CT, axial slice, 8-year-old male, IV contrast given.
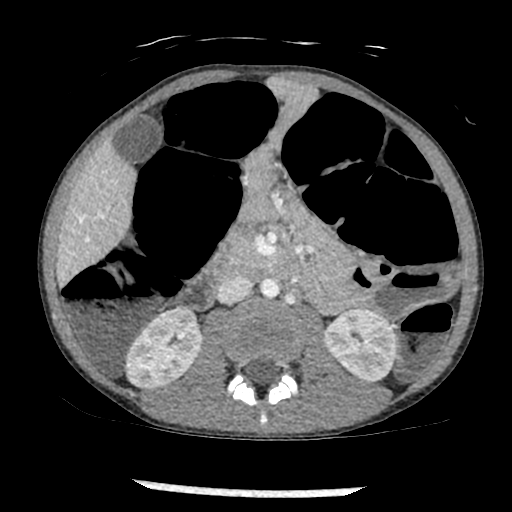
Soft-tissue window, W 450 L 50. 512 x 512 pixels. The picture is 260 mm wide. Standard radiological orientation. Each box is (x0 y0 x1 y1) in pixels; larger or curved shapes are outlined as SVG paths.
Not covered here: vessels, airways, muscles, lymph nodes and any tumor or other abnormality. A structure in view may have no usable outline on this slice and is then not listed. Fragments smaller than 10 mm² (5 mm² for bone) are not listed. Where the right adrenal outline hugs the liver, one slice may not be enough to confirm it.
On this slice:
Liver: outline M105 142L117 161L135 170L127 228L103 255L59 286L58 252L68 204L86 164Z
Large intestine: outline M240 78L267 86L275 94L279 110L266 139L241 163L244 195L239 213L209 260L133 338L125 355L122 373L115 378L108 377L94 365L76 338L64 313L60 290L116 246L134 244L130 224L136 176L164 141L161 107L165 99L202 84Z; outline M326 91L350 94L378 109L387 123L379 154L381 161L395 172L431 182L445 192L454 215L459 244L452 262L422 270L397 268L343 242L300 199L282 166L280 146L287 127Z; outline M437 302H448L454 308V318L449 334L437 356L422 374L412 381L402 383L393 373L397 354L398 323L408 312Z
Gallbladder: (109 115 161 162)
Small intestine: (122 234 131 244); outline M271 77L308 84L317 89V94L284 128L273 158V165L280 175L271 197L279 215H285L280 194V187L285 186L335 238L364 256L405 272H426L456 263L461 270V278L453 297L413 307L396 319L363 306L325 315L305 296L295 277L293 263L279 257L281 241L275 230L268 229L256 235L243 230L230 234L246 196L245 160L268 140L280 117V100L266 81Z; outline M390 127L400 130L413 141L428 162L435 178L434 181L402 173L393 169L386 163L382 153L387 132Z
Right kidney: outline M174 309L190 310L196 317L201 342L195 358L181 375L161 386L147 388L133 384L126 374V360L133 343L154 319Z
Duodenum: outline M278 260H285L292 266V272L286 279L265 278L252 280L242 276H230L219 284L213 302L208 308L199 310L186 306H177L175 304L185 288L203 270L226 266L260 268Z
Pancreas: outline M237 232L245 234L260 253L273 254L276 258L270 262L258 266H243L221 263L222 255L230 240Z
Left kidney: outline M352 309L375 312L388 322L393 331L395 340L393 360L388 372L379 379L369 380L350 372L335 359L326 345L324 338L326 329L342 313Z
Bones: outline M237 375L241 376L243 379L242 382L245 383L247 387L253 390V395L256 402L254 404L250 405L240 399H235L233 397V392L229 391L228 387Z; outline M284 375L289 376L295 382L296 391L295 393L291 392L289 397L283 398L273 404L269 401L270 390L278 385L282 380V376Z
Skin surface: outline M216 64L305 65L351 80L418 124L443 150L467 191L477 220L483 258V286L475 326L461 357L442 382L419 401L388 419L322 439H227L165 431L135 417L92 386L69 363L52 335L40 293L38 239L46 204L63 168L98 125L137 96L179 72Z